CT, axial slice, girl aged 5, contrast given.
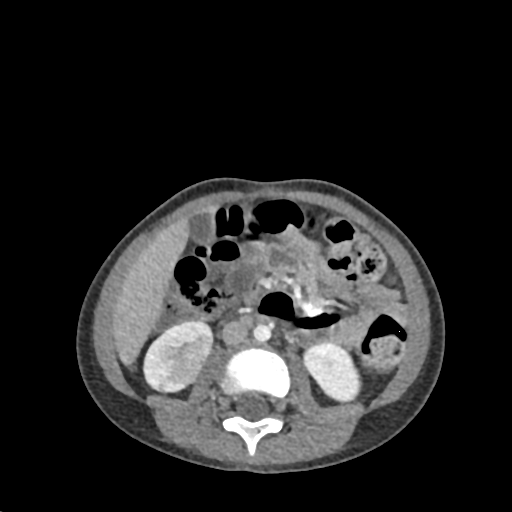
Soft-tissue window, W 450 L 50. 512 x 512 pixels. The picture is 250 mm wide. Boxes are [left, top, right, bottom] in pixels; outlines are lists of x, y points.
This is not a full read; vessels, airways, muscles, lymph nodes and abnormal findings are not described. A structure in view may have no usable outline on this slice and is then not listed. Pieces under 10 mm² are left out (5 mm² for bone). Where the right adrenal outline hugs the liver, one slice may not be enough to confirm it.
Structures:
[{"structure": "liver", "location": ["outline 181,219 184,220 185,243 169,268 157,311 132,365 128,367 121,360 114,341 113,312 116,300 128,273 146,248 160,233", "[208, 205, 216, 212]"]},
{"structure": "gallbladder", "location": ["outline 199,211 206,211 210,213 213,221 213,234 211,240 206,244 202,244 195,241 190,236 187,230 187,218 190,215"]},
{"structure": "small intestine", "location": ["outline 271,197 285,197 319,207 318,226 312,237 322,244 325,267 351,285 373,284 398,290 400,301 408,308 407,320 404,322 393,313 382,310 369,320 355,345 320,341 302,346 285,325 256,315 254,305 245,305 235,289 225,282 224,274 206,258 194,253 193,248 195,245 208,246 213,241 214,214 219,207 236,202 246,208"]},
{"structure": "large intestine", "location": ["outline 187,255 198,256 214,267 218,273 211,285 228,286 235,292 237,298 231,306 213,319 187,319 155,332 153,323 164,298 169,273 176,262", "outline 330,211 338,212 349,219 383,249 388,262 387,271 396,278 392,285 383,282 352,283 328,268 325,254 327,243 320,217", "outline 382,312 392,315 404,326 407,338 403,353 396,366 387,372 374,373 365,370 361,366 358,360 358,347 368,324 375,316"]},
{"structure": "right kidney", "location": ["outline 192,321 206,324 212,332 211,346 198,374 189,384 176,391 166,392 155,389 147,382 144,375 144,359 149,347 169,329"]},
{"structure": "left kidney", "location": ["outline 321,343 330,343 339,346 352,359 359,374 360,385 357,394 350,401 339,401 328,396 304,364 304,352 308,348"]},
{"structure": "bones", "location": ["outline 235,416 243,418 249,422 256,422 264,418 273,418 279,420 282,423 282,426 277,432 268,432 264,434 257,441 255,445 255,450 251,455 245,440 237,432 229,431 223,426 224,420", "outline 252,348 274,353 283,361 287,368 289,387 282,397 256,389 235,389 234,383 228,374 227,367 235,355"]},
{"structure": "skin surface", "location": ["outline 214,178 258,181 315,179 336,184 389,218 423,258 443,310 443,358 437,380 421,409 385,443 348,461 317,469 285,473 216,469 172,457 132,438 108,419 90,395 78,365 76,335 82,303 94,276 118,242 145,216 188,186"]}]